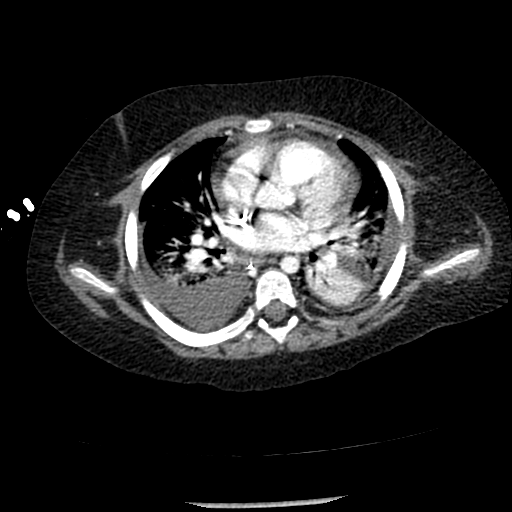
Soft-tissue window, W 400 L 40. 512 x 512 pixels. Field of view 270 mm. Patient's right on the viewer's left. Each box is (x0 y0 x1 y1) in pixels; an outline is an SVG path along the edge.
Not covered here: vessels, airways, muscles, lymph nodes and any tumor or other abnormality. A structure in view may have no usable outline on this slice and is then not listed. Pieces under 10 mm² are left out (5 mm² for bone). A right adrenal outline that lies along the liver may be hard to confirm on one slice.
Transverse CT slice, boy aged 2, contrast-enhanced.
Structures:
The right lung is at outline M215 134L227 138L229 149L227 163L214 188L217 209L206 221L213 227L211 234L198 230L191 236L181 271L157 274L146 262L141 249L138 222L141 197L175 155L193 142Z. Heart: outline M283 131L306 132L339 148L359 175L355 200L345 218L303 249L283 254L244 249L228 238L220 223L213 183L216 164L228 151L249 140Z. The esophagus is at (245 258 262 271). Spinal canal at (266 301 287 322). The left lung is at outline M342 141L351 142L357 146L375 165L387 191V203L384 209L369 211L355 205L354 200L360 186V176L353 162L340 148L339 144Z. The bones are at outline M77 268H81L89 272L108 287L112 288L113 290L107 291L78 276L79 273L76 271Z; (125 213 137 267); outline M166 156H168L169 158L164 167L153 180L144 189H142V180L148 169L159 159Z; outline M144 300L176 325L190 332L202 334L217 331L236 322L250 307L254 313L253 318L241 331L234 336L206 346H193L177 340L164 331L147 311L143 303Z; (247 120 270 132); (256 272 295 308); outline M293 316L297 318V321L286 332L281 341H279L258 324L259 320L262 319L270 329L282 328L288 324L289 320Z; outline M379 160L382 161L390 169L395 177L403 202V216L401 220L399 219L394 210L388 187L378 166Z; outline M402 245L405 246V256L400 275L392 290L382 299L380 287Z; outline M470 250H477V252H475L474 255L468 259L455 263L450 267H445L431 274H427L425 272L447 262L459 254Z. Skin surface at outline M314 75L355 78L390 91L450 137L484 169L510 212V296L500 306L473 319L432 331L333 375L289 387L248 392L166 382L130 373L78 346L40 314L30 297L26 276L36 208L69 160L106 119L138 98L165 88Z.